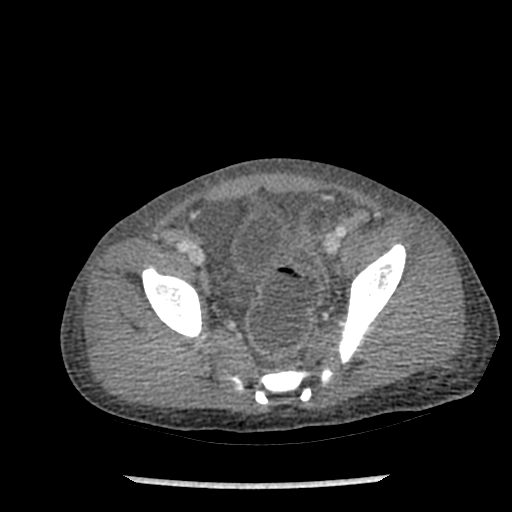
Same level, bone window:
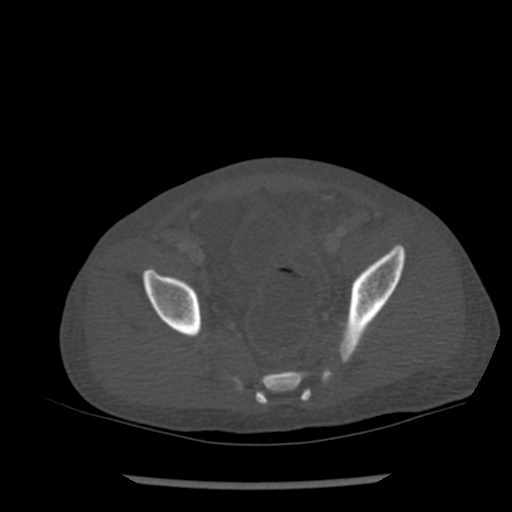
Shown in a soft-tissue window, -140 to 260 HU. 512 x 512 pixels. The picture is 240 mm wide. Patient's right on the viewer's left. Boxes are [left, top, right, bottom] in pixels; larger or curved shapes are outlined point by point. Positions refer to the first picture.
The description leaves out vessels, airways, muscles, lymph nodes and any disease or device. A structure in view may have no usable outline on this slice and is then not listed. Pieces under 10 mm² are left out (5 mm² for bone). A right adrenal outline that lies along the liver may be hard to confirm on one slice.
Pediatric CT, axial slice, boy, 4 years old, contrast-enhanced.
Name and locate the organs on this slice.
Large bowel: outline 308,204 326,205 331,216 331,226 319,243 321,259 320,272 310,264 290,261 292,241 301,218 302,210. Bladder at outline 260,206 281,218 288,231 289,240 279,265 264,277 250,279 241,274 234,266 231,256 231,243 234,234 245,218. Rectum at outline 287,261 309,268 319,277 323,284 323,299 299,345 285,357 268,357 250,343 247,314 260,284. The bone is at outline 150,267 160,275 172,276 183,280 194,289 198,297 201,316 201,329 196,336 186,336 172,329 156,313 146,295 142,278 144,270; [232, 377, 242, 389]; [255, 391, 267, 404]; outline 283,371 304,372 305,375 293,389 282,391 273,391 268,389 261,380 267,374 278,373; [300, 388, 310, 401]; [322, 369, 331, 381]; outline 396,244 400,244 405,251 404,266 399,281 386,303 368,325 355,350 348,360 343,362 339,346 344,329 343,324 347,319 352,282 370,264. The body surface (skin) is at outline 263,158 306,159 357,172 414,200 449,229 479,277 497,321 497,334 490,356 467,394 420,411 392,413 337,426 258,434 181,431 137,423 107,413 81,395 64,365 60,329 72,284 99,240 116,223 160,194 219,168.